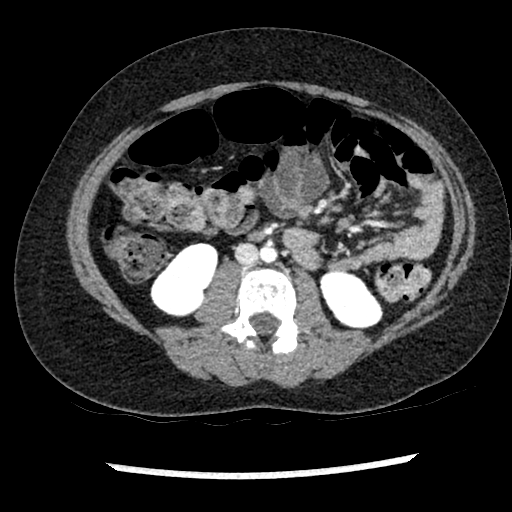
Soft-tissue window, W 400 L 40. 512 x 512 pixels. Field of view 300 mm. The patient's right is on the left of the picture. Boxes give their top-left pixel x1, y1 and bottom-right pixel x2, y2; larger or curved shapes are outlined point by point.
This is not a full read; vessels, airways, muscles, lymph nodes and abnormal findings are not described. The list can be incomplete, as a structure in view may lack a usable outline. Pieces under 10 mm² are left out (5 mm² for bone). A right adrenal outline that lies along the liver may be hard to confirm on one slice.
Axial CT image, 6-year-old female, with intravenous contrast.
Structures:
Small bowel: outline [316, 95, 399, 128, 432, 157, 443, 179, 446, 209, 439, 242, 430, 257, 395, 257, 352, 270, 310, 271, 292, 258, 290, 250, 281, 244, 285, 228, 311, 230, 320, 235, 319, 255, 325, 260, 332, 260, 365, 250, 421, 221, 414, 216, 419, 193, 395, 183, 377, 197, 355, 203, 356, 188, 336, 164, 327, 139, 319, 145, 330, 180, 325, 191, 289, 218, 278, 217, 270, 211, 257, 191, 267, 171, 262, 152, 306, 127, 310, 102]. Large bowel at outline [251, 154, 262, 160, 265, 170, 255, 189, 259, 216, 247, 233, 229, 236, 221, 231, 212, 238, 198, 231, 162, 233, 169, 250, 167, 263, 145, 281, 134, 284, 128, 283, 116, 263, 102, 253, 100, 234, 103, 226, 118, 221, 123, 213, 122, 202, 107, 184, 106, 174, 111, 169, 126, 166, 172, 180, 208, 183]; outline [265, 85, 285, 88, 304, 103, 307, 114, 302, 128, 286, 134, 285, 125, 283, 133, 275, 141, 243, 144, 225, 138, 218, 127, 217, 151, 191, 164, 156, 167, 134, 163, 128, 158, 128, 145, 167, 116, 193, 106, 211, 113, 214, 101, 223, 92]; outline [398, 259, 410, 259, 423, 262, 429, 265, 433, 272, 429, 287, 418, 299, 411, 303, 404, 301, 384, 302, 373, 280, 374, 271, 380, 264]. Right kidney: outline [195, 243, 205, 243, 215, 249, 217, 262, 213, 275, 203, 292, 202, 302, 198, 308, 185, 315, 167, 313, 153, 301, 152, 284, 157, 275, 177, 255]. Left kidney at outline [331, 271, 347, 272, 361, 280, 380, 306, 381, 315, 378, 321, 368, 327, 359, 328, 345, 325, 337, 318, 326, 302, 321, 289, 322, 277]. Bone at outline [266, 269, 282, 274, 294, 291, 295, 307, 292, 318, 297, 327, 297, 344, 287, 353, 275, 353, 273, 350, 273, 344, 279, 337, 276, 332, 281, 325, 281, 320, 267, 309, 256, 311, 248, 317, 248, 322, 256, 333, 247, 335, 241, 342, 222, 329, 233, 323, 240, 314, 238, 296, 242, 279, 249, 272]; x1=246 y1=341 x2=253 y2=347. The body surface (skin) is at outline [255, 27, 324, 32, 373, 46, 419, 72, 455, 108, 487, 153, 510, 213, 510, 294, 499, 319, 479, 351, 459, 371, 400, 403, 373, 411, 327, 415, 257, 408, 214, 415, 154, 417, 124, 413, 89, 401, 46, 370, 31, 350, 20, 325, 14, 294, 14, 265, 28, 206, 81, 109, 119, 71, 151, 52, 187, 38].